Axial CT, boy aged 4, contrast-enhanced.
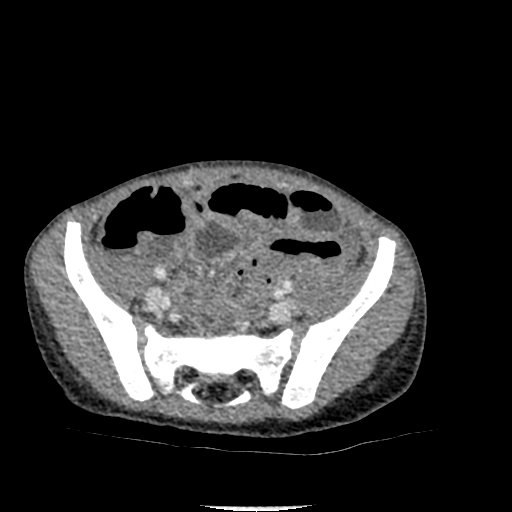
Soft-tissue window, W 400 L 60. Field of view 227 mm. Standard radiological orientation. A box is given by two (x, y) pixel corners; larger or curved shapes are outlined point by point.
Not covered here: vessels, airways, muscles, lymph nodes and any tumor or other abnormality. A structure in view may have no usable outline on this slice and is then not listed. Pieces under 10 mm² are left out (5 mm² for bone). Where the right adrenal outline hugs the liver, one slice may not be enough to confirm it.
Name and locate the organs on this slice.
| Label | Position |
|---|---|
| Small bowel | outline (221, 180) (252, 182) (277, 189) (318, 191) (339, 205) (357, 239) (336, 235) (274, 235) (250, 251) (223, 280) (220, 296) (226, 312) (222, 319) (214, 325) (194, 327) (173, 305) (171, 285) (195, 226) (208, 213) (206, 196) (210, 187); area 23.5 cm² |
| Large bowel | outline (198, 180) (208, 186) (204, 196) (206, 213) (193, 225) (177, 265) (150, 264) (122, 274) (104, 269) (98, 259) (96, 238) (103, 217) (117, 200) (137, 188); outline (278, 236) (339, 238) (355, 244) (355, 255) (346, 269) (338, 275) (290, 273) (280, 277) (254, 305) (246, 308) (229, 305) (222, 295) (222, 286) (227, 277) (246, 257); area 25.5 cm² |
| Bone | outline (70, 221) (80, 225) (82, 251) (96, 283) (106, 296) (131, 316) (137, 332) (136, 343) (141, 365) (153, 392) (147, 399) (134, 399) (126, 391) (93, 318) (67, 276) (64, 240); outline (148, 325) (165, 338) (207, 339) (253, 335) (270, 339) (290, 329) (293, 332) (289, 347) (291, 355) (281, 368) (277, 388) (269, 393) (264, 391) (258, 375) (249, 368) (240, 368) (227, 374) (209, 373) (186, 364) (174, 370) (172, 387) (167, 390) (167, 384) (161, 384) (152, 375) (144, 359) (144, 347) (148, 339) (144, 331); (180, 384)-(198, 403); (227, 391)-(250, 405); outline (381, 237) (395, 243) (392, 272) (385, 289) (334, 352) (320, 378) (314, 398) (297, 408) (283, 404) (282, 396) (302, 339) (310, 326) (332, 318) (357, 295) (374, 264) |
| Body surface (skin) | outline (210, 160) (262, 161) (297, 168) (353, 196) (403, 233) (415, 253) (423, 279) (426, 329) (417, 371) (399, 396) (351, 423) (281, 439) (208, 435) (147, 425) (89, 412) (65, 396) (42, 359) (27, 310) (24, 269) (35, 238) (51, 220) (79, 202) (167, 168) |